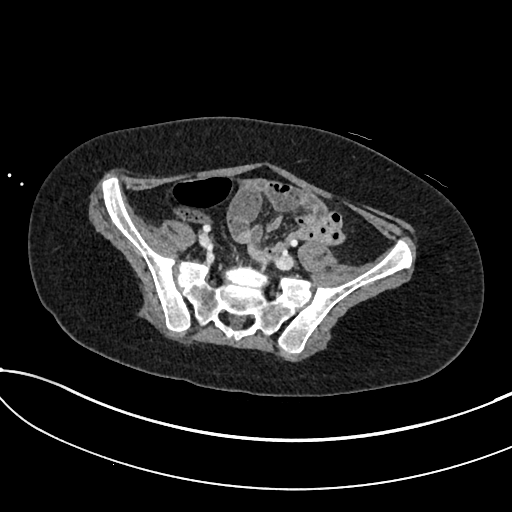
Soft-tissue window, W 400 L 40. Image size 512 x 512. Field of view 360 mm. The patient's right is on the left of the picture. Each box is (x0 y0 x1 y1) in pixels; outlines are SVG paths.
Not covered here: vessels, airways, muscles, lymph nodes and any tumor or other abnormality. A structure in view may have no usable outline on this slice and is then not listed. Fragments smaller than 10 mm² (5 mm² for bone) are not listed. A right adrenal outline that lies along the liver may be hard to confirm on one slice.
CT, axial slice, 12 y, boy, contrast given.
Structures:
[{"structure": "large bowel", "location": ["(171 176 233 222)"], "area": "area 10.6 cm²"},
{"structure": "small bowel", "location": ["outline M258 177L307 190L331 211L340 213L343 218L341 230L345 234L343 242L328 245L316 240L292 238L290 246L283 248L274 260L263 263L253 259L243 243L233 240L226 216L238 191L237 180Z with a hole M262 193L278 211L299 206L312 211L311 214L297 216L294 221L300 227L270 248H263L259 244L263 235L261 224L251 229L249 227L261 210Z", "(265 214 283 231)"], "area": "area 27.9 cm²"},
{"structure": "bone", "location": ["outline M110 178L117 180L127 214L147 246L160 256L171 258L174 261L171 266L172 279L189 314V325L185 329L177 331L167 326L166 316L146 259L113 222L107 210L102 185L104 181Z", "outline M183 262L207 267L203 284L208 289L216 290L232 284L227 272L248 268L265 277V281L256 289L268 302H274L282 294L283 278L308 282L310 296L302 305L296 306L293 314L271 333L258 328L252 334L237 339L233 334L228 336L212 319L202 323L196 316L194 305L183 293L184 288L178 282Z with a hole M223 308L233 313H252L256 322L246 331L227 329L217 319V313Z", "outline M400 240L407 245L411 254V263L408 267H403L393 273L374 279L344 296L315 327L299 352L287 351L281 346L278 341L280 337L298 314L312 302L319 287H339L361 276L381 262Z"]},
{"structure": "body surface (skin)", "location": ["outline M210 116L308 126L345 136L434 185L467 223L481 259V312L473 334L461 352L436 373L412 383L325 397H273L219 391L149 375L106 359L71 339L43 305L30 271V215L43 182L67 154L97 136L127 128Z"]}]